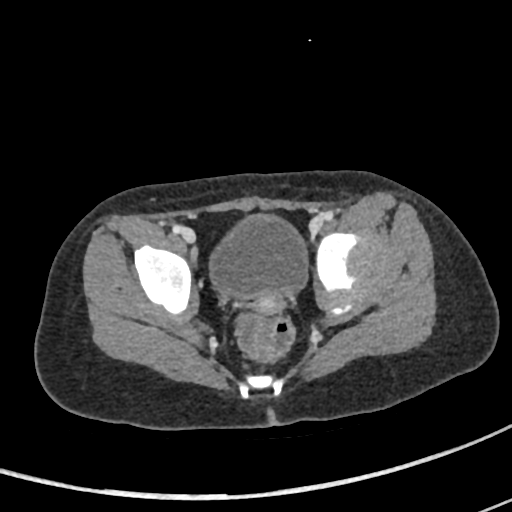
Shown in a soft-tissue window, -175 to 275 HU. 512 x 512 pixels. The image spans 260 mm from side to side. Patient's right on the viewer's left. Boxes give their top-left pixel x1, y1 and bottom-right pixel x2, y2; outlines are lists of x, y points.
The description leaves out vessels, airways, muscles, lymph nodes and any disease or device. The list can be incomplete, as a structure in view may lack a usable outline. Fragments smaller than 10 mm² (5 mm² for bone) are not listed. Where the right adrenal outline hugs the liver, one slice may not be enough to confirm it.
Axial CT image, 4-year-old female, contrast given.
On this slice:
Urinary bladder at outline [258, 213, 282, 218, 303, 240, 308, 260, 305, 284, 294, 293, 266, 294, 253, 299, 220, 293, 210, 277, 210, 258, 245, 216]. The rectum is at outline [242, 311, 260, 312, 273, 316, 278, 315, 292, 323, 295, 338, 283, 359, 276, 363, 267, 364, 257, 361, 244, 353, 237, 342, 234, 332, 234, 320]. The uterus and cervix are at outline [264, 296, 282, 296, 286, 302, 286, 305, 282, 309, 273, 314, 248, 307, 240, 307, 239, 305, 240, 302, 254, 302]. The left femoral head is at x1=360 y1=257 x2=367 y2=266. Other bones: outline [145, 245, 171, 252, 182, 258, 187, 264, 190, 272, 190, 290, 187, 304, 180, 312, 172, 313, 161, 304, 153, 302, 142, 287, 134, 256, 136, 250]; x1=240 y1=385 x2=247 y2=397; x1=248 y1=376 x2=271 y2=387; x1=273 y1=381 x2=281 y2=394; outline [334, 233, 353, 234, 356, 237, 356, 242, 348, 251, 345, 262, 347, 275, 354, 278, 348, 289, 336, 288, 328, 290, 318, 274, 318, 249, 322, 240, 326, 236]; x1=333 y1=305 x2=350 y2=313. Skin surface at outline [307, 170, 357, 170, 383, 176, 425, 197, 451, 219, 479, 259, 498, 309, 497, 339, 490, 355, 480, 366, 381, 411, 255, 430, 158, 431, 107, 423, 71, 413, 47, 394, 38, 378, 34, 360, 35, 337, 46, 284, 60, 246, 87, 213, 115, 194, 144, 185, 241, 172].